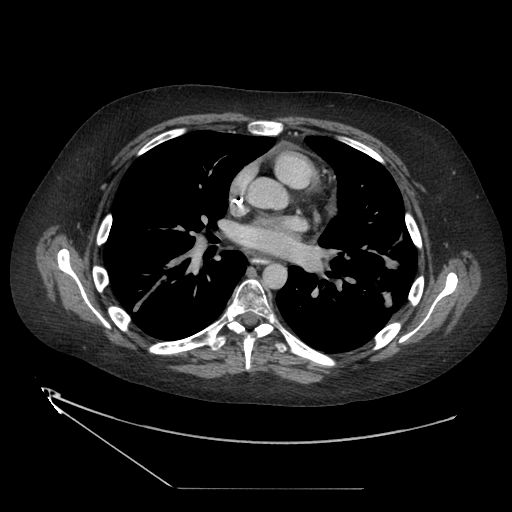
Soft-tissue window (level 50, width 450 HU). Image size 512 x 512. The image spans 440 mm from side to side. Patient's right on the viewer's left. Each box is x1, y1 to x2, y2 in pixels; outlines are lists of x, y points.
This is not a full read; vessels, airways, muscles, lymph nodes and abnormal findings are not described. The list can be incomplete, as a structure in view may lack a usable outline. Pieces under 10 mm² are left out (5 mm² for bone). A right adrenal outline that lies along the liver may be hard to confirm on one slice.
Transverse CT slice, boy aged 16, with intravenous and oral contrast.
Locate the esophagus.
At x1=250 y1=257 x2=269 y2=263.
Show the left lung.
Outline [308, 136, 325, 136, 358, 150, 389, 173, 401, 195, 403, 224, 417, 254, 413, 279, 399, 308, 367, 341, 353, 349, 335, 353, 317, 349, 303, 340, 282, 316, 276, 302, 276, 295, 288, 280, 290, 266, 298, 266, 304, 272, 314, 274, 318, 281, 326, 280, 339, 292, 344, 283, 357, 283, 350, 275, 328, 275, 332, 270, 331, 262, 340, 252, 346, 260, 351, 258, 343, 249, 324, 247, 318, 242, 338, 214, 338, 177, 334, 168, 306, 142] with a hole [403, 228, 404, 240, 389, 254, 400, 263, 397, 270, 388, 270, 379, 256, 360, 249, 366, 243, 384, 253] with a hole [378, 276, 380, 288, 392, 292, 394, 303, 387, 309, 371, 284, 372, 279] with a hole [316, 285, 323, 289, 313, 298, 309, 293]; 118.3 cm².
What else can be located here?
Right lung: outline [197, 130, 266, 136, 273, 140, 273, 144, 233, 176, 227, 192, 227, 208, 215, 221, 216, 227, 209, 227, 208, 217, 201, 213, 201, 229, 188, 232, 194, 238, 193, 244, 172, 257, 162, 268, 165, 271, 178, 268, 185, 261, 187, 266, 183, 274, 196, 276, 204, 265, 204, 253, 209, 247, 215, 247, 212, 259, 216, 262, 225, 250, 240, 252, 247, 260, 245, 270, 223, 309, 210, 323, 186, 337, 160, 339, 139, 327, 114, 293, 105, 255, 113, 221, 112, 206, 122, 178, 136, 159, 159, 144] with a hole [177, 223, 187, 230, 159, 229, 173, 227] with a hole [164, 273, 168, 281, 132, 313, 134, 303] with a hole [196, 284, 198, 289, 196, 297, 193, 298, 193, 288]; x1=208 y1=232 x2=217 y2=243; 152.9 cm²
Spinal canal: x1=241 y1=312 x2=258 y2=325
Bones: outline [64, 248, 69, 252, 70, 266, 80, 281, 89, 302, 92, 307, 109, 324, 110, 326, 108, 328, 102, 323, 84, 301, 75, 280, 69, 274, 62, 271, 58, 267, 57, 253]; x1=92 y1=266 x2=108 y2=291; x1=97 y1=215 x2=111 y2=244; x1=108 y1=306 x2=129 y2=330; outline [183, 128, 185, 128, 185, 132, 157, 143, 142, 153, 138, 153, 145, 144, 155, 137, 171, 130]; outline [249, 279, 254, 279, 260, 284, 267, 304, 281, 327, 311, 349, 327, 356, 333, 362, 332, 365, 317, 364, 292, 352, 284, 334, 277, 327, 259, 337, 254, 329, 262, 323, 267, 323, 268, 319, 257, 315, 250, 309, 255, 308, 252, 303, 248, 302, 247, 297, 252, 294, 260, 298, 263, 294, 259, 288, 254, 289, 247, 283, 242, 286, 237, 295, 239, 299, 244, 301, 246, 311, 233, 318, 243, 326, 242, 332, 237, 333, 226, 325, 222, 326, 216, 336, 222, 337, 224, 342, 217, 349, 212, 349, 210, 345, 204, 344, 174, 354, 157, 354, 150, 351, 152, 346, 160, 342, 182, 340, 217, 322, 234, 301, 236, 290]; x1=243 y1=335 x2=253 y2=369; x1=248 y1=121 x2=281 y2=135; x1=277 y1=344 x2=285 y2=351; outline [337, 136, 344, 136, 371, 148, 379, 154, 383, 160, 379, 161, 375, 159, 362, 150, 339, 140]; outline [391, 323, 398, 323, 400, 325, 398, 332, 384, 346, 374, 349, 376, 345, 376, 335]; outline [450, 272, 453, 272, 457, 276, 458, 282, 456, 288, 450, 294, 444, 296, 437, 302, 429, 317, 413, 334, 405, 341, 400, 342, 400, 338, 415, 329, 427, 315, 434, 300, 444, 288, 446, 276]; outline [407, 214, 413, 219, 417, 226, 421, 238, 420, 247, 414, 243, 406, 225, 405, 218]; x1=408 y1=276 x2=423 y2=305
Skin surface: outline [175, 84, 283, 92, 347, 92, 406, 106, 444, 126, 470, 161, 503, 238, 509, 287, 501, 315, 491, 331, 457, 364, 418, 387, 376, 399, 324, 407, 219, 403, 175, 395, 116, 377, 38, 339, 20, 318, 10, 290, 12, 243, 24, 209, 66, 143, 97, 110, 123, 96]